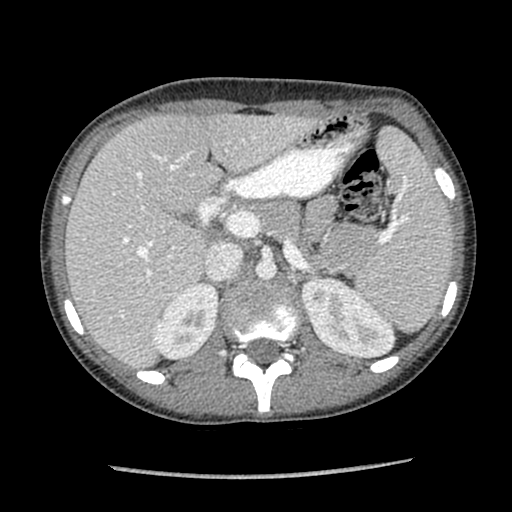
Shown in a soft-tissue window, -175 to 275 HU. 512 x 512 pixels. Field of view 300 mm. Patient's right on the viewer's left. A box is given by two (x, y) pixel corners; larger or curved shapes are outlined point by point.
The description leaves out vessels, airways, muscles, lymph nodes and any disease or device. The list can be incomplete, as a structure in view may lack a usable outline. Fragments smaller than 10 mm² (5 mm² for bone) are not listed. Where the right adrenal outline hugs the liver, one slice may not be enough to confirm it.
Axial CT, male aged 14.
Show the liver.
Outline (174, 114) (309, 114) (318, 118) (292, 142) (244, 169) (234, 172) (220, 162) (223, 174) (194, 210) (164, 211) (176, 221) (209, 235) (203, 253) (204, 276) (182, 285) (165, 299) (151, 328) (152, 343) (160, 358) (144, 369) (137, 369) (107, 353) (84, 325) (68, 278) (65, 233) (82, 177) (103, 146) (139, 120).
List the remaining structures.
Spinal canal: (246, 338)-(282, 364)
Gallbladder: (174, 211)-(198, 225)
Spleen: outline (388, 124) (404, 132) (422, 153) (445, 206) (452, 235) (450, 268) (444, 289) (426, 323) (412, 333) (398, 328) (380, 314) (356, 284) (360, 271) (393, 240) (398, 230) (396, 186) (375, 147) (378, 131)
Stomach: outline (346, 110) (366, 114) (369, 133) (319, 193) (308, 197) (243, 199) (220, 189) (220, 184) (226, 179) (294, 144) (326, 115)
Pancreas: outline (234, 199) (248, 202) (280, 199) (297, 201) (300, 205) (298, 232) (316, 250) (326, 242) (330, 228) (335, 223) (379, 228) (376, 239) (380, 246) (352, 276) (343, 273) (319, 274) (292, 240) (279, 240) (269, 235) (257, 214) (249, 209) (232, 211) (223, 221) (231, 235) (249, 242) (247, 246) (242, 247) (234, 241) (212, 244) (208, 228)
Duodenum: outline (215, 188) (217, 188) (220, 192) (224, 194) (232, 196) (232, 198) (206, 226) (202, 226) (196, 210) (202, 205)
Small intestine: (301, 195)-(337, 245)
Large intestine: (340, 146)-(383, 220)
Left adrenal gland: (289, 266)-(317, 289)
Right kidney: outline (195, 283) (208, 284) (216, 292) (217, 311) (213, 329) (205, 343) (190, 356) (182, 359) (166, 357) (155, 343) (156, 322) (175, 296) (184, 288)
Left kidney: outline (317, 279) (344, 284) (388, 323) (393, 331) (394, 342) (387, 352) (379, 356) (349, 355) (330, 347) (318, 336) (302, 294) (306, 283)
Bones: (62, 196)-(70, 203); outline (66, 300) (69, 300) (71, 302) (76, 311) (83, 328) (82, 333) (76, 331) (68, 319) (64, 307); (137, 371)-(164, 384); outline (240, 354) (244, 354) (248, 361) (256, 365) (263, 374) (273, 363) (279, 359) (285, 361) (291, 368) (289, 373) (280, 374) (274, 380) (271, 387) (268, 411) (260, 412) (258, 410) (257, 394) (252, 382) (245, 377) (240, 377) (234, 374) (234, 359); outline (282, 306) (284, 306) (282, 309) (286, 311) (288, 315) (295, 316) (295, 324) (289, 332) (288, 336) (284, 340) (277, 340) (264, 336) (256, 337) (246, 342) (240, 340) (240, 337) (237, 334) (237, 332) (242, 335) (250, 333) (256, 329) (255, 326) (257, 324) (260, 324) (263, 321) (265, 321) (264, 322) (266, 324) (271, 324) (273, 327) (275, 327) (275, 329) (278, 332) (281, 332) (284, 329) (281, 323) (287, 317) (284, 315) (281, 318) (277, 319) (279, 315) (276, 312) (276, 310); (285, 354)-(293, 360); (371, 356)-(398, 372); outline (437, 168) (442, 169) (450, 178) (454, 188) (454, 196) (452, 198) (448, 197) (442, 191) (434, 173); outline (450, 282) (455, 283) (456, 294) (449, 311) (445, 315) (442, 315) (441, 311) (443, 307) (443, 301)
Skin surface: outline (216, 76) (313, 79) (398, 88) (409, 93) (426, 109) (453, 150) (469, 188) (475, 217) (476, 256) (471, 292) (457, 327) (442, 349) (416, 377) (391, 395) (360, 409) (324, 419) (223, 425) (179, 423) (147, 413) (113, 394) (80, 364) (63, 340) (48, 306) (40, 265) (42, 211) (50, 182) (63, 155) (93, 119) (115, 104) (168, 82)